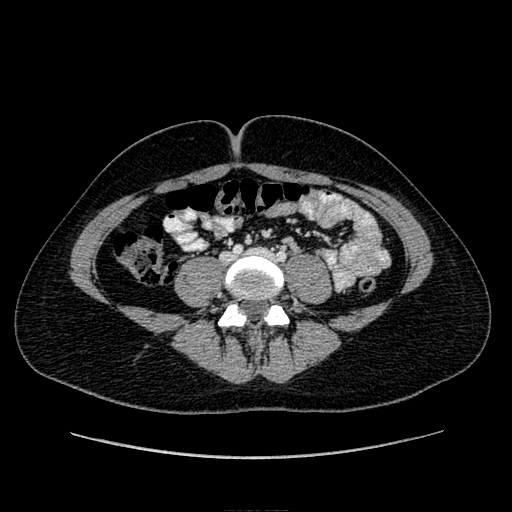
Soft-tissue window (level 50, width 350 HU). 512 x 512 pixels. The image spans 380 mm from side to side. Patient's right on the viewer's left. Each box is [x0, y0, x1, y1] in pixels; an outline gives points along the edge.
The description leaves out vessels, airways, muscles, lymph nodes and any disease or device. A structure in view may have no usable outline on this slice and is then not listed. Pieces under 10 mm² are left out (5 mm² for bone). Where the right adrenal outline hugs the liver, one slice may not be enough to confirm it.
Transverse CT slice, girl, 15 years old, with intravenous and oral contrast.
Outlined structures:
- Small intestine: outline 313,188 341,194 363,206 377,219 383,231 382,245 390,256 388,269 363,275 350,288 336,292 326,262 314,250 336,250 351,241 354,230 348,222 335,228 325,228 297,212 279,217 251,215 219,240 207,229 198,228 196,233 210,244 198,253 179,247 163,226 166,216 175,210 188,207 201,212 256,212 282,201 297,200
- Large intestine: outline 154,222 158,223 163,230 165,251 168,254 181,256 175,278 166,285 149,285 138,281 126,265 114,258 111,251 111,238 117,230 129,227 142,232 146,224; outline 243,176 253,176 261,183 267,181 301,182 310,187 294,199 281,199 254,211 227,208 204,210 190,205 171,208 166,204 165,195 171,190 183,189 204,182 224,183 232,177; [359, 277, 376, 293]
- Skeleton: [218, 304, 246, 326]; outline 250,255 265,258 274,264 283,275 283,283 280,286 278,286 275,280 268,273 262,269 258,269 255,267 251,269 246,267 238,270 234,274 233,278 229,282 227,282 226,275 227,271 231,266 239,259; [265, 305, 289, 324]
- Outer skin contour: outline 273,114 322,122 366,142 388,159 452,228 475,262 489,297 489,333 482,351 472,364 411,399 375,409 351,413 241,411 183,417 119,407 38,374 24,359 16,340 14,316 20,288 46,240 101,170 136,141 169,126 209,120 238,128 254,118